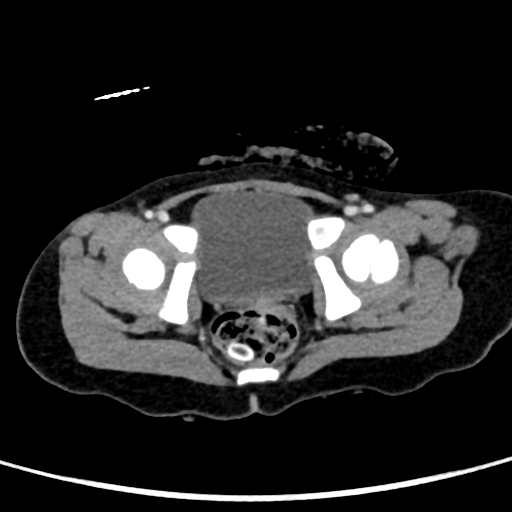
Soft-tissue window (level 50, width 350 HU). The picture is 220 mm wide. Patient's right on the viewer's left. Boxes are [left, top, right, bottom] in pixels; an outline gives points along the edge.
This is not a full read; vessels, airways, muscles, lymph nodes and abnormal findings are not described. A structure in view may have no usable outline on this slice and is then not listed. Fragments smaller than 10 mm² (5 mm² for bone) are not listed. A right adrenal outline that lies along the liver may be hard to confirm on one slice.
Axial CT image, 3 y, female, with contrast.
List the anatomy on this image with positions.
The urinary bladder is at outline 233,191 286,196 304,202 310,208 306,229 310,285 305,293 268,292 228,301 208,301 202,296 198,280 199,237 193,211 203,198; 21.1 cm². Rectum at outline 260,304 281,304 289,309 298,328 297,344 288,356 271,365 235,364 213,345 210,323 222,310; 8.4 cm². The uterus and cervix are at [246, 294, 275, 303]. Right femoral head: outline 138,248 144,248 151,251 160,260 163,266 164,278 162,282 153,289 142,289 137,287 127,279 124,273 124,258 131,251; 2.5 cm². Left femoral head at outline 370,234 374,235 380,242 389,239 397,253 397,271 391,279 383,283 373,281 369,275 363,281 354,280 346,273 342,265 343,254 349,246 361,236; 4.0 cm². Other bones at outline 181,262 193,262 195,264 195,269 191,278 186,300 187,319 183,323 177,323 169,321 162,317 160,315 160,311 164,306 175,269 177,265; outline 170,226 189,227 196,232 196,243 191,253 187,251 181,251 166,237 164,231; [238, 368, 278, 383]; outline 323,218 339,218 343,221 344,226 338,237 328,246 323,248 315,248 310,239 308,227 313,220; outline 320,256 325,256 331,260 337,274 360,301 360,305 357,309 335,319 329,319 326,315 326,293 315,264 315,260. Skin surface at outline 234,160 270,160 323,176 339,176 378,188 395,186 411,192 442,193 470,188 510,192 510,335 473,365 443,375 407,393 337,395 307,401 279,413 235,421 182,421 154,417 105,397 66,391 43,379 22,354 16,319 22,286 45,246 75,218 149,182 174,172 203,172.